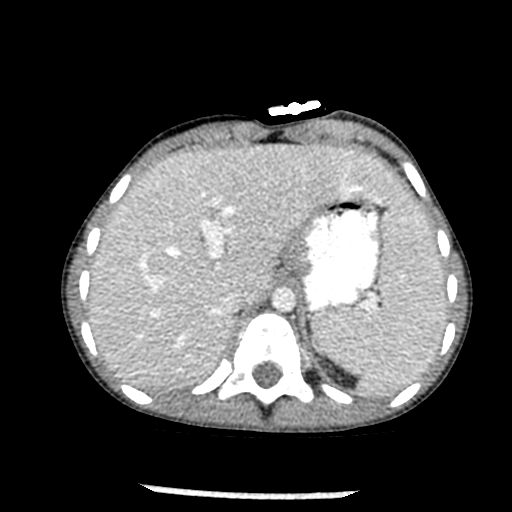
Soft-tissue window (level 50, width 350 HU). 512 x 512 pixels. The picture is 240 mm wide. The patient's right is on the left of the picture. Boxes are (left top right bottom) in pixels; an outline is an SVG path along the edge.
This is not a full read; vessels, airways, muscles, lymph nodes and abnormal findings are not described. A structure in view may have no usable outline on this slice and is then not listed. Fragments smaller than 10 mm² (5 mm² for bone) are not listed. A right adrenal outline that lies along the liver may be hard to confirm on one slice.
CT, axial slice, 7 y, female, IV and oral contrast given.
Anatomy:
Liver: outline M264 144L344 148L379 160L411 192L433 230L437 245L429 233L399 207H389L360 195L324 201L308 211L281 250L278 268L266 297L238 309L221 355L206 376L192 385L172 389L139 387L120 378L104 363L89 319L90 279L107 218L139 177L166 156Z; about 95.3 cm² on this slice
Spinal canal: (252 361 282 387)
Esophagus: (282 243 303 270)
Stomach: outline M350 199L371 202L381 210L378 220L381 247L375 281L356 303L308 311L299 277L306 251L295 238L315 210Z; about 16.8 cm² on this slice
Left adrenal gland: (311 329 322 355)
Spleen: outline M389 209L405 214L432 245L442 270L446 313L441 339L422 373L401 390L374 397L359 390L361 378L357 373L329 357L317 338L312 320L323 312L355 306L370 310L377 303L383 249L381 219Z; about 30.3 cm² on this slice
Skeleton: (79 271 89 299); (81 322 96 354); (87 228 100 253); (110 175 130 202); (121 385 151 404); outline M223 359L228 361L231 367V371L226 377L217 386L209 391L199 394L193 393V389L203 383L218 368Z; outline M266 313L283 318L293 332L300 357V373L313 396L309 401L305 402L295 395L283 393L266 403L249 391H241L223 399L219 397L222 386L233 373L234 355L242 339L240 334L253 319Z with a hole M268 359L281 366L283 376L274 386L264 389L254 381L251 371L255 364Z; (322 384 351 403); (391 383 419 406); (404 163 425 196); (437 230 449 256); (441 323 454 353); (447 275 457 301)
Outer skin contour: outline M331 110L370 118L403 142L421 168L461 246L471 277V316L461 349L441 383L418 405L397 418L378 425L331 433H261L194 427L143 414L114 398L93 378L80 359L66 326L61 302V278L68 250L104 190L148 141L180 123L204 116L235 114L283 124L306 116L318 118Z